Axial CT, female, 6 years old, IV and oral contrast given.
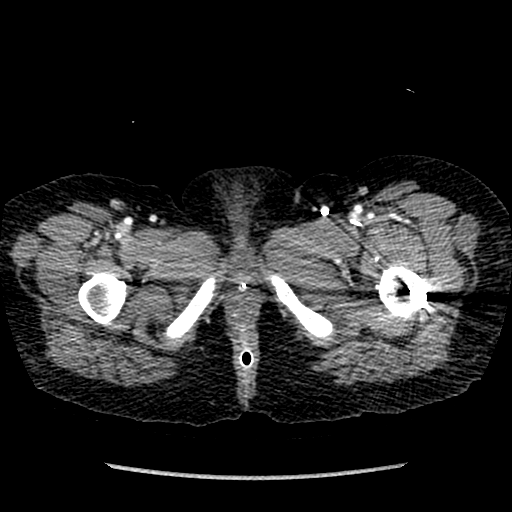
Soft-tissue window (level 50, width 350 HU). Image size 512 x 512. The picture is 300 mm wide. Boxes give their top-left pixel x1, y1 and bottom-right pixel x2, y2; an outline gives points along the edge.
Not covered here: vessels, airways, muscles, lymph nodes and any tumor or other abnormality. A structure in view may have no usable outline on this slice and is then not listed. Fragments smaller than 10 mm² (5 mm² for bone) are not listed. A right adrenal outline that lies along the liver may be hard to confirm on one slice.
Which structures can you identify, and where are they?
| Label | Position |
|---|---|
| Right proximal femur | x1=79 y1=273 x2=125 y2=322 |
| Left proximal femur | x1=378 y1=265 x2=432 y2=315 |
| Other bones | outline [209, 278, 213, 279, 213, 289, 211, 291, 212, 295, 197, 318, 191, 326, 179, 337, 172, 337, 168, 335, 168, 327, 188, 306, 204, 282]; outline [274, 276, 277, 276, 282, 279, 287, 284, 302, 305, 319, 314, 330, 323, 331, 331, 327, 335, 318, 337, 305, 328, 289, 307, 279, 299, 276, 287, 272, 282, 272, 277] |
| Skin surface | outline [400, 154, 438, 158, 465, 169, 482, 181, 510, 214, 510, 298, 482, 373, 461, 394, 394, 415, 369, 413, 337, 421, 283, 423, 252, 413, 204, 426, 188, 426, 146, 423, 89, 411, 46, 393, 32, 379, 20, 355, 1, 297, 1, 214, 16, 195, 56, 178, 80, 173, 118, 176, 177, 194, 195, 177, 218, 168, 262, 165, 278, 168, 296, 178, 308, 178, 319, 174, 345, 174, 378, 158] |